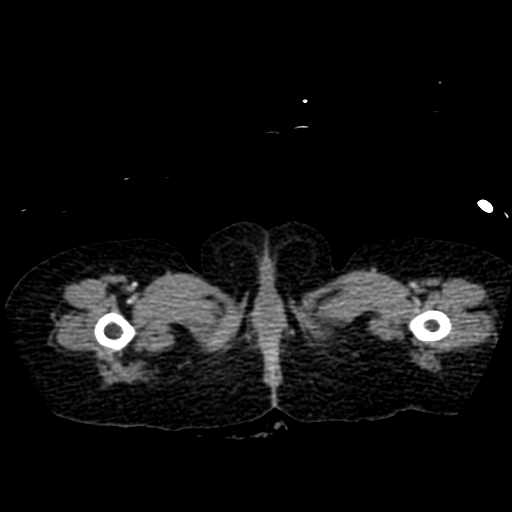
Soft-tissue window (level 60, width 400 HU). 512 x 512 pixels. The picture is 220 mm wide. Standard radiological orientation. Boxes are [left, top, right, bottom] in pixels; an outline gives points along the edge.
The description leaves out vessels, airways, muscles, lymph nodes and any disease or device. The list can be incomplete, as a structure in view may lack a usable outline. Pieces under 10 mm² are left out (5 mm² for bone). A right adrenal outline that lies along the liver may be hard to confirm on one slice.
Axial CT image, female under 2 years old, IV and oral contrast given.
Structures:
| Label | Position |
|---|---|
| Upper right femur | outline 109,312 113,312 121,316 135,330 135,334 133,337 123,347 117,350 100,344 96,340 94,335 94,327 96,323 103,315 |
| Upper left femur | outline 430,310 438,310 445,313 449,318 451,330 444,338 437,341 419,341 409,329 408,324 414,317 |
| Body surface (skin) | outline 241,222 305,224 317,231 339,256 346,256 376,240 415,236 468,244 508,262 511,268 510,303 488,361 464,402 444,414 405,412 382,419 331,423 271,418 232,428 189,431 89,425 67,419 49,405 25,365 6,308 12,289 30,269 65,250 118,239 159,240 192,254 215,232 |